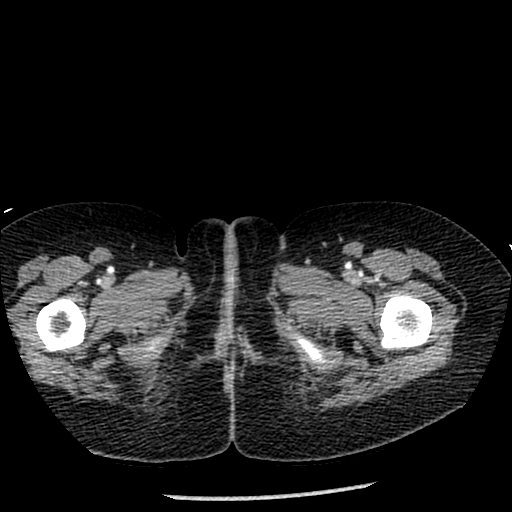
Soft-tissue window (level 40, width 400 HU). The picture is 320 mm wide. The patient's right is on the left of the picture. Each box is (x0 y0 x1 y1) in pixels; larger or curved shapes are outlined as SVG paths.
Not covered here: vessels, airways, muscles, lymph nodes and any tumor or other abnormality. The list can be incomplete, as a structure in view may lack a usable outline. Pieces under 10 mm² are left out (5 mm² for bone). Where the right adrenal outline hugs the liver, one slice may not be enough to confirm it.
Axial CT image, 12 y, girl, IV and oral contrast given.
Outlined structures:
The right proximal femur is at (36 300 84 349); about 7.5 cm² on this slice. The left proximal femur is at (380 297 431 346); about 8.6 cm² on this slice. Other bones: (298 339 323 360). Outer skin contour: outline M375 200L414 204L448 218L484 244L510 272V297L495 344L479 379L456 410L423 429L374 449L322 461H264L235 451L194 461H122L103 457L89 449L54 412L26 368L1 297L0 271L1 229L21 216L70 202H116L149 210L183 235L207 218L229 220L258 216L282 226L321 206Z.